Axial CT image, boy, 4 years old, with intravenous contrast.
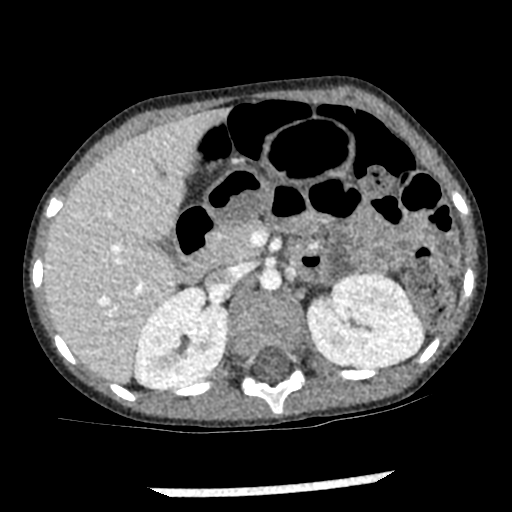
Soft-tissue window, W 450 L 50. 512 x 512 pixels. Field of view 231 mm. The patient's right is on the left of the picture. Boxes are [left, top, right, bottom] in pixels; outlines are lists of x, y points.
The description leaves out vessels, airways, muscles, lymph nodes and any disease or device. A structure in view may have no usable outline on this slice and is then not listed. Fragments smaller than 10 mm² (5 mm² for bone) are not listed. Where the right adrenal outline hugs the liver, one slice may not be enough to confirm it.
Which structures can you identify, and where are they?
[{"structure": "liver", "location": ["outline 218,109 225,109 223,116 197,137 192,162 184,176 185,191 172,228 160,235 156,242 173,265 175,289 148,314 135,343 129,381 118,383 102,377 71,351 53,319 46,294 44,263 51,224 75,182 105,154 146,130"]},
{"structure": "right kidney", "location": ["outline 191,287 204,291 206,304 221,305 227,311 227,338 221,359 198,382 172,389 147,387 137,380 134,372 140,334 160,304"]},
{"structure": "gallbladder", "location": ["[158, 235, 176, 257]"]},
{"structure": "duodenum", "location": ["outline 234,166 254,168 266,179 270,187 267,204 263,211 248,221 232,228 221,228 213,240 214,261 208,272 196,284 180,285 177,267 183,258 175,241 176,218 186,204 197,201 216,178"]},
{"structure": "large bowel", "location": ["outline 261,98 336,102 364,108 400,134 436,178 453,209 462,258 455,305 446,326 439,333 426,331 402,281 404,265 427,234 428,223 421,214 406,209 394,194 372,193 354,181 350,174 352,139 341,123 318,115 304,117 275,131 266,140 259,162 231,155 210,168 194,165 200,136 222,120 232,106"]},
{"structure": "pancreas", "location": ["[214, 222, 261, 263]"]},
{"structure": "vertebral canal", "location": ["[251, 344, 290, 383]"]},
{"structure": "stomach", "location": ["outline 311,118 329,120 345,129 351,146 349,158 343,167 323,179 307,183 287,181 266,164 267,144 280,130"]},
{"structure": "small bowel", "location": ["outline 338,174 345,175 368,194 391,196 401,209 417,215 425,224 425,233 395,275 376,271 349,273 327,287 298,278 287,255 288,235 276,230 268,221 266,211 272,185 280,182 310,185"]},
{"structure": "left kidney", "location": ["outline 368,273 385,276 400,286 419,320 423,342 414,355 391,365 360,368 334,363 324,357 314,343 307,322 308,307 343,278"]},
{"structure": "bone", "location": ["[32, 260, 43, 287]", "[46, 198, 62, 217]", "[55, 335, 75, 363]", "[110, 384, 135, 401]", "[175, 381, 209, 395]", "outline 297,370 301,373 304,380 300,388 290,392 284,398 282,404 282,411 280,413 275,413 266,400 262,397 250,396 244,392 242,385 246,378 251,378 256,383 265,383 271,388 274,388 279,383 287,380", "[341, 369, 375, 380]", "[419, 339, 438, 363]", "[452, 192, 467, 214]", "[463, 269, 473, 296]"]},
{"structure": "body surface (skin)", "location": ["outline 318,76 356,78 383,91 442,147 469,187 483,225 487,274 478,313 461,343 425,384 398,402 358,413 276,425 186,427 145,423 116,414 84,395 57,370 44,352 32,328 24,298 24,254 30,225 41,198 56,175 96,130 123,110 144,100 181,92"]}]